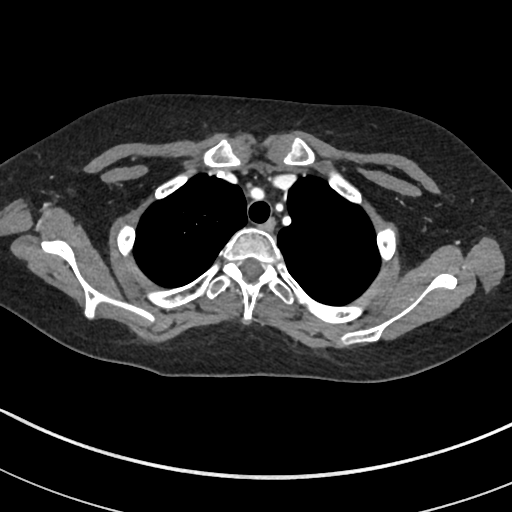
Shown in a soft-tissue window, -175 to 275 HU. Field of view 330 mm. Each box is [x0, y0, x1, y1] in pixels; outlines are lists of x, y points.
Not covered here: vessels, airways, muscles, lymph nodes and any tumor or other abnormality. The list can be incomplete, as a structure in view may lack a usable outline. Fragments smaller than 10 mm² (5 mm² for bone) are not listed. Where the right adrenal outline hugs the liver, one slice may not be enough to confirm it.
CT, axial slice, 11-year-old female, contrast given.
Anatomy:
The right lung is at outline 198,174 238,186 245,199 246,213 255,202 264,202 269,207 269,214 261,222 248,215 245,224 230,236 202,273 182,285 166,287 152,280 136,261 136,229 152,204 173,194. The spinal canal is at [241, 258, 261, 279]. Esophagus at [258, 217, 274, 231]. The left lung is at outline 308,175 323,179 340,196 360,206 375,232 379,269 365,290 343,305 329,305 312,298 288,271 278,246 279,231 292,222 287,208 288,191 299,178. Bones: outline 55,240 63,241 71,248 80,275 93,289 108,298 135,306 148,312 152,315 153,320 152,321 134,311 107,301 98,302 94,308 93,316 87,316 85,314 85,291 74,273 72,267 64,258 57,254 44,251 41,246 41,243 43,241; [117, 226, 134, 255]; outline 230,262 237,266 241,272 241,278 252,285 259,281 265,271 264,267 269,264 275,270 276,277 289,288 291,286 278,271 278,264 282,264 300,288 315,302 331,307 355,306 360,308 361,312 349,321 327,322 315,315 306,303 301,303 297,296 293,298 291,304 287,305 266,282 258,290 251,317 246,319 242,288 229,275 227,276 229,284 212,298 204,292 185,303 169,308 162,307 149,298 153,292 185,286 216,265 217,270 209,281 211,283 216,278 227,275 223,268; outline 179,176 186,177 186,180 181,185 163,197 157,198 155,196 155,192 159,187; [204, 140, 239, 167]; [221, 228, 280, 262]; [284, 138, 314, 165]; outline 333,174 338,175 355,189 359,193 361,200 359,202 352,201 333,188 329,182; outline 443,273 450,274 456,279 457,282 455,287 452,289 438,287 427,292 409,311 388,324 382,330 379,337 376,340 353,341 350,343 344,343 341,340 342,336 348,333 373,328 400,314 424,292 437,276; [377, 229, 395, 259]. Skin surface: outline 149,94 211,94 316,104 382,106 421,116 445,128 511,188 510,325 425,371 389,381 351,383 306,377 161,375 74,351 3,309 0,305 1,162 96,108.